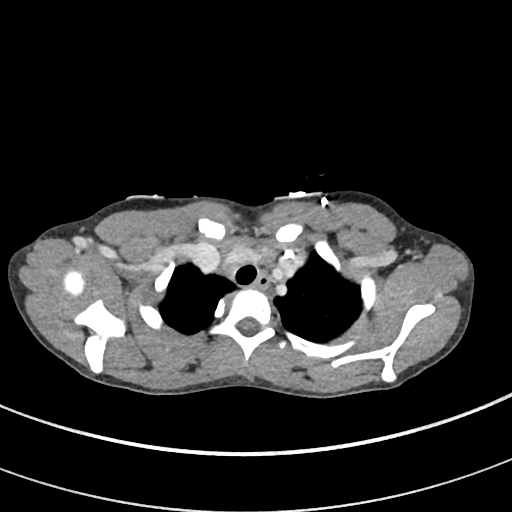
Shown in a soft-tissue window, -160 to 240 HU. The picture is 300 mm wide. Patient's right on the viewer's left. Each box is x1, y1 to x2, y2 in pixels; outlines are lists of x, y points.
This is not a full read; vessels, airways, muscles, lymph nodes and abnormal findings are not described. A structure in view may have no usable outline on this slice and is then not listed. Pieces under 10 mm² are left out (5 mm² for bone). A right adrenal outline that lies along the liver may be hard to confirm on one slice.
Axial CT image, 7-year-old male, contrast given.
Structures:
The right lung is at outline [187, 264, 194, 266, 204, 276, 225, 278, 233, 285, 233, 288, 217, 301, 210, 323, 193, 333, 184, 333, 174, 328, 164, 320, 160, 311, 160, 305, 166, 297, 174, 271]. The spinal canal is at x1=238 y1=318 x2=259 y2=335. The esophagus is at x1=256 y1=272 x2=270 y2=288. Left lung at outline [313, 253, 342, 279, 359, 289, 359, 313, 342, 332, 325, 341, 306, 339, 287, 329, 274, 302, 276, 297, 283, 297, 288, 292, 288, 281, 307, 264]. The bones are at x1=65 y1=272 x2=83 y2=294; outline [98, 300, 101, 300, 103, 306, 114, 317, 122, 321, 124, 332, 122, 336, 109, 336, 106, 339, 102, 356, 102, 368, 99, 372, 95, 372, 90, 367, 85, 355, 85, 344, 89, 337, 94, 336, 97, 333, 87, 325, 78, 324, 75, 321, 75, 318]; x1=140 y1=306 x2=161 y2=328; outline [170, 262, 173, 262, 174, 267, 169, 280, 165, 287, 158, 291, 155, 287, 155, 281, 170, 264]; x1=198 y1=218 x2=224 y2=239; outline [245, 290, 255, 290, 265, 296, 270, 309, 269, 320, 267, 323, 262, 324, 253, 316, 247, 315, 238, 320, 234, 324, 234, 327, 245, 337, 254, 336, 268, 327, 274, 331, 274, 334, 271, 337, 258, 344, 252, 350, 247, 359, 241, 346, 231, 336, 212, 332, 212, 330, 221, 324, 229, 314, 237, 294]; x1=215 y1=300 x2=224 y2=317; x1=276 y1=224 x2=302 y2=242; outline [288, 334, 297, 336, 314, 344, 324, 346, 335, 346, 345, 344, 348, 342, 353, 343, 337, 355, 323, 358, 319, 356, 309, 356, 300, 349, 295, 348, 292, 345, 288, 337]; outline [321, 241, 327, 244, 336, 257, 339, 262, 339, 269, 336, 268, 332, 263, 318, 253, 316, 249, 316, 244]; outline [418, 304, 431, 304, 434, 307, 434, 310, 429, 315, 420, 319, 413, 326, 403, 342, 395, 351, 392, 360, 392, 370, 395, 376, 394, 379, 387, 381, 382, 378, 381, 375, 385, 362, 380, 357, 358, 359, 340, 364, 335, 367, 332, 365, 333, 361, 345, 356, 380, 350, 391, 345, 400, 333, 404, 318, 408, 310, 412, 306]; x1=361 y1=277 x2=375 y2=308. Skin surface at outline [336, 190, 360, 191, 381, 199, 409, 222, 453, 242, 464, 252, 473, 268, 471, 310, 461, 338, 437, 363, 391, 391, 322, 399, 251, 387, 226, 387, 176, 396, 147, 395, 110, 387, 88, 379, 48, 350, 28, 328, 12, 297, 8, 266, 17, 251, 55, 226, 84, 218, 130, 196, 209, 196, 258, 204, 291, 192].